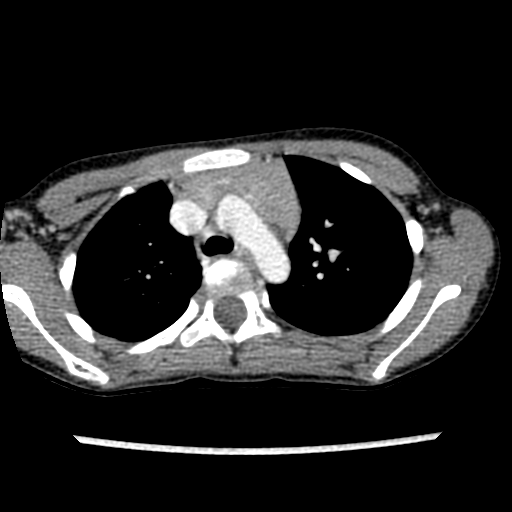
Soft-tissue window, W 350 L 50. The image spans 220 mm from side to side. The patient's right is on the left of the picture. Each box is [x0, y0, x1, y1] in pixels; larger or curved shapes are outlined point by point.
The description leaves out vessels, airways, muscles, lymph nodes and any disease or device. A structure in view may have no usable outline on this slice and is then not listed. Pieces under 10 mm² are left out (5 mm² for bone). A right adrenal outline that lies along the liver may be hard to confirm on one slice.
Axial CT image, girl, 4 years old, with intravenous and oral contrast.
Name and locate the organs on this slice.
Spinal canal: [214, 295, 246, 329]. Right lung at outline 153,186 166,192 170,198 167,222 189,241 199,267 199,284 182,313 167,326 142,338 125,339 98,330 84,317 74,288 78,257 88,237 109,212 124,199. The left lung is at outline 291,157 307,158 337,168 373,188 395,210 403,224 411,255 407,282 394,306 366,329 333,334 311,331 284,318 272,304 270,289 290,278 290,247 302,222 302,200 290,169 with a hole 310,236 324,246 322,254 311,250 307,242 with a hole 328,247 339,252 332,263 324,254. Thymus at outline 265,155 279,156 285,164 300,209 299,222 287,243 237,193 228,191 215,206 202,207 191,201 180,186 170,182 175,174 192,174 234,166. The esophagus is at [234, 245, 256, 269]. Bones at outline 8,284 20,287 26,293 33,306 35,316 38,321 57,343 75,357 99,369 107,376 107,380 102,383 97,379 86,378 72,373 68,369 62,356 24,312 13,302 4,298 2,290 3,286; [60, 254, 75, 289]; [66, 313, 94, 342]; [120, 187, 134, 196]; outline 192,300 196,303 198,307 197,312 172,341 169,343 158,345 147,352 131,353 129,351 133,347 153,337 172,325 183,315; outline 210,300 212,303 212,314 214,320 230,338 220,339 211,333 197,340 191,345 185,346 180,338 182,333 203,314 206,303; [187, 150, 248, 170]; [206, 258, 233, 283]; outline 249,291 255,294 258,301 258,306 264,317 272,322 277,330 252,335 240,341 236,341 233,337 247,318 247,309 240,295; [264, 295, 269, 307]; [340, 162, 370, 182]; outline 447,285 458,285 460,287 460,292 455,297 442,302 432,312 425,325 413,339 391,359 385,369 384,374 381,377 376,378 373,375 373,373 380,363 395,351 416,329 427,315 439,291; outline 417,280 419,280 421,284 412,306 396,325 391,329 383,332 382,330 390,314 410,286; [406, 220, 423, 252]. The skin surface is at outline 308,127 362,130 397,144 443,190 477,209 492,226 499,245 499,272 495,287 478,321 451,350 416,371 368,389 287,381 193,381 116,395 95,395 45,374 27,362 1,306 1,211 10,202 57,168 89,156 160,144.